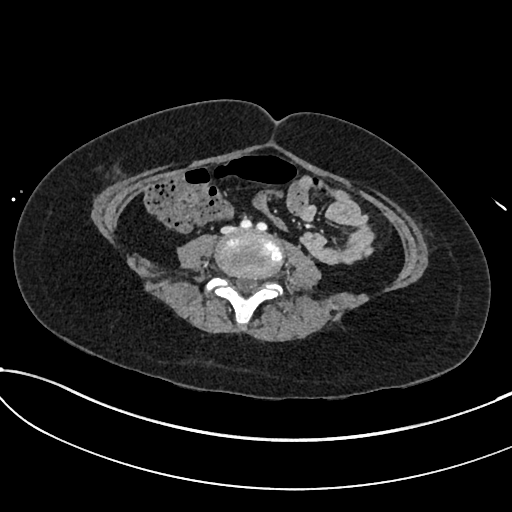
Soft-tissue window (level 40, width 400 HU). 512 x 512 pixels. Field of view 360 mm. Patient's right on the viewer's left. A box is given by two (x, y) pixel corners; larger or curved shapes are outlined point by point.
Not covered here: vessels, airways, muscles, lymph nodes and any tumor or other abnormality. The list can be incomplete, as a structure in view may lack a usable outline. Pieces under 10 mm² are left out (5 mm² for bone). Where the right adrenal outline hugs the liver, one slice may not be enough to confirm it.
Axial CT image, boy aged 12, with contrast.
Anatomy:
[{"structure": "large intestine", "location": ["outline (201, 166) (209, 170) (211, 182) (233, 205) (232, 218) (198, 225) (188, 234) (167, 227) (149, 213) (144, 205) (144, 193) (147, 188) (186, 170)", "(213, 153)-(298, 185)", "outline (262, 189) (283, 190) (284, 193) (282, 197) (277, 197) (270, 194) (265, 198) (265, 203) (269, 211) (278, 216) (285, 223) (288, 228) (287, 231) (283, 231) (280, 229) (253, 205) (253, 195) (258, 190)"]},
{"structure": "small intestine", "location": ["outline (310, 174) (322, 178) (359, 202) (367, 214) (369, 222) (376, 231) (376, 245) (362, 260) (349, 264) (323, 263) (317, 260) (301, 242) (300, 237) (303, 233) (314, 231) (330, 245) (344, 246) (353, 232) (350, 226) (337, 223) (325, 216) (326, 210) (335, 200) (332, 196) (320, 194) (312, 188) (307, 198) (316, 205) (313, 220) (305, 221) (289, 211) (286, 203) (289, 186) (301, 176)"]},
{"structure": "skeleton", "location": ["outline (215, 278) (224, 280) (226, 282) (224, 286) (230, 287) (244, 300) (249, 299) (260, 290) (266, 289) (266, 286) (271, 284) (278, 285) (281, 288) (281, 292) (274, 288) (273, 290) (277, 292) (276, 296) (262, 300) (255, 307) (247, 321) (239, 322) (237, 320) (236, 312) (231, 302) (227, 298) (218, 295) (215, 292) (221, 286) (216, 285) (208, 289) (208, 283)", "(264, 242)-(281, 260)"]},
{"structure": "outer skin contour", "location": ["outline (221, 99) (250, 102) (277, 117) (312, 112) (355, 124) (403, 153) (441, 189) (475, 235) (489, 272) (489, 307) (483, 330) (474, 348) (456, 368) (408, 387) (382, 389) (343, 399) (252, 399) (231, 393) (187, 389) (122, 369) (63, 341) (36, 318) (16, 279) (14, 239) (24, 206) (41, 180) (71, 152) (110, 130) (168, 108)"]}]